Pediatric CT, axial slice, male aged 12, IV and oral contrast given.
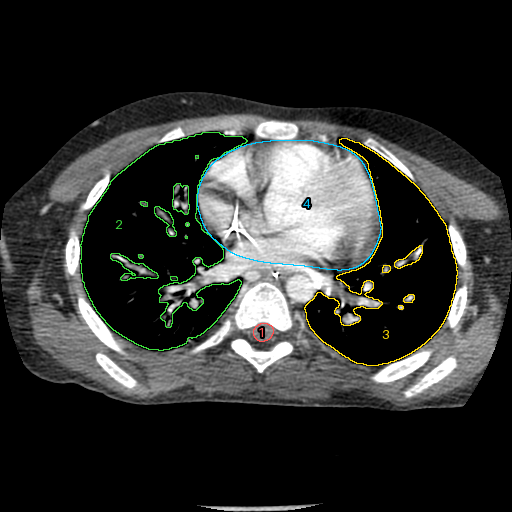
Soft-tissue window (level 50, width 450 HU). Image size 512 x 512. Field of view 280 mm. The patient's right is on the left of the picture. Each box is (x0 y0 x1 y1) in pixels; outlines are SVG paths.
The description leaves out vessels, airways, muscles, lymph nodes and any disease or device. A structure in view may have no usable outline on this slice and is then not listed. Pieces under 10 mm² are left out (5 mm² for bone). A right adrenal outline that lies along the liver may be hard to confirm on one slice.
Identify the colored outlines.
1: spinal canal
2: right lung
3: left lung
4: heart
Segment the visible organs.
Spinal canal: (253 323 273 341)
Right lung: outline M202 132L242 136L247 140L212 159L197 186L195 217L201 228L222 247L223 258L208 267L196 257L192 261L194 275L181 283L161 287L158 290L161 295L159 301L168 304L160 317L169 327L172 313L183 302L193 310L203 302L196 293L205 286L228 284L237 279L241 284L225 310L203 333L189 337L186 343L177 347L148 349L113 330L93 306L82 281V235L88 215L118 173L158 144Z with a hole M177 183L188 187L189 208L186 214L172 205L173 187Z with a hole M156 206L170 214L176 232L174 236L166 231L169 225L155 214Z with a hole M112 253L134 263H142L158 276L122 280L120 278L125 273L135 274L113 260L110 257Z
Left lung: outline M341 138L359 142L374 151L419 188L446 225L457 267L451 305L439 329L411 353L378 365L356 363L323 342L310 328L304 309L316 293L321 292L338 301L334 312L340 316L342 324L349 325L360 319L354 308H377L382 303L364 294L373 287L371 281H365L358 294L336 278L367 263L382 236L380 211L368 164L339 143Z with a hole M420 245L422 252L417 260L399 268L394 265Z
Heart: outline M270 140H313L333 144L351 151L362 161L372 183L381 226L377 243L363 263L337 270L257 261L230 252L207 232L197 206L198 188L206 170L231 150Z
Esophagus: (270 269 281 281)
Bones: (65 233 79 273); outline M81 298L105 325L112 339L119 348L118 351L106 345L92 331L82 317L79 310V301Z; outline M107 174V185L99 197L91 206L88 208H84L82 206L86 202L92 189L99 181L103 180Z; outline M99 353L106 356L121 370L131 377L135 381V384L130 388L111 376L98 363L96 355Z; (161 128 183 141); outline M227 321H229L230 323L229 329L217 343H214L203 349H197L214 336Z; outline M237 339H242L247 342L254 351L268 352L282 342L289 343L292 349L289 353L275 360L260 372L252 363L233 349L232 343Z; (235 282 291 330); (256 121 297 140); outline M368 138L384 141L387 149L409 170L411 177L375 149L368 146L365 143Z; outline M423 351L428 352L429 354L427 359L423 364L413 371L402 377L388 382L376 381L374 379L376 375L391 364L409 358Z; outline M449 357L455 359L456 365L448 374L420 391H413L411 395H406L405 393L407 391L419 383L428 373Z; outline M464 286L467 293L466 306L458 322L453 327L450 325L448 317L456 293Z; outline M450 226L453 227L459 234L465 248L466 256L465 263L463 265L458 262L454 253V248L449 231Z
Skin surface: outline M183 91L226 94L282 106H352L393 112L445 134L494 174L510 212V299L489 360L463 402L452 407L403 411L213 401L137 404L77 385L43 379L27 367L1 299L2 211L14 193L71 137L91 122L131 102Z